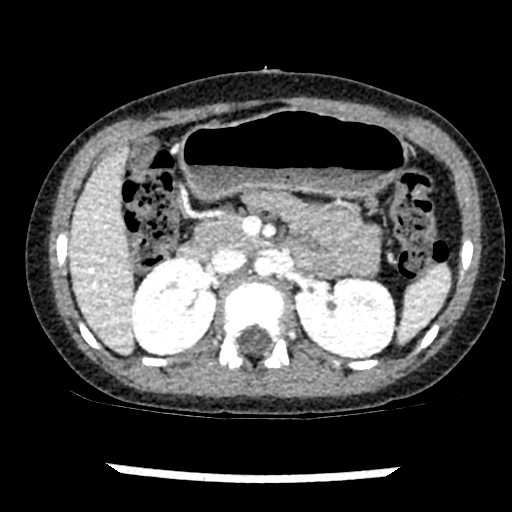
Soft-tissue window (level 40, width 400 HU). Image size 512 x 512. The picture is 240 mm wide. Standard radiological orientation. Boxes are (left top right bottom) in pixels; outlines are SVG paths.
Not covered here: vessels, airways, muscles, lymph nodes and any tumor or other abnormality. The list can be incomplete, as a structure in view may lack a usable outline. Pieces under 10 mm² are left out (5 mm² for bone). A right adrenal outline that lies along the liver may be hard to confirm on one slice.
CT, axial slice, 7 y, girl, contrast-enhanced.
On this slice:
| Organ or tissue | Where |
|---|---|
| Vertebral canal | (243 330 267 355) |
| Liver | outline M121 147L128 151L119 178V213L133 283L129 325L134 350L128 355L110 349L85 321L74 295L69 253L71 221L78 197L98 164Z |
| Gallbladder | (129 137 157 170) |
| Spleen | outline M441 266L445 267L451 276V286L445 301L424 327L403 344L396 345V333L406 289Z |
| Stomach | outline M283 107L306 108L382 124L403 140L407 150L406 162L381 190L364 197L253 186L215 200L198 199L179 165V150L185 135L198 126L226 125Z |
| Pancreas | outline M231 213H235L241 218L240 228L245 234L256 235L262 239L264 245L260 249L251 253L232 247H222L214 250L206 242L200 239H195L192 236L194 228L202 220L225 218Z |
| Duodenum | (177 240 211 261); (284 236 304 258) |
| Small bowel | outline M248 189L282 191L302 200H315L323 204L324 211L342 207L353 212L360 225L379 226L382 244L376 277L342 276L332 280L299 267L296 261L306 252L305 245L288 232V226L282 220H264L251 213L241 199Z |
| Large bowel | outline M160 148L169 150L176 159L174 180L179 214L177 245L170 255L139 276L132 268L126 246L120 201L121 177L127 167L135 172L144 170Z; outline M410 167L418 168L433 178L434 190L428 195L434 202L437 228L450 247V259L447 262L436 265L414 281L404 279L396 270L395 260L400 251V244L394 236V222L390 217L395 180Z |
| Right kidney | outline M172 258H188L201 265L209 279L216 305L211 323L198 341L177 353L155 354L145 349L134 334L132 306L135 294L148 273L159 263Z |
| Left kidney | outline M345 278L380 283L394 303L395 321L391 339L385 348L369 357H342L327 351L309 337L298 316L296 294L314 290L334 293L336 282Z |
| Bone | (56 234 67 264); (80 324 98 347); (142 358 166 366); outline M253 282L271 286L282 295L283 310L277 319L279 333L275 337L284 341L288 363H282L277 368L268 367L264 363L272 354L277 343L270 333L257 323L247 325L234 338L236 355L241 358L242 362L237 367L230 368L227 363L223 365L219 361L221 346L227 333L224 328L226 323L225 300L243 283Z; (350 360 376 369); (420 325 438 347); (461 241 472 269) |
| Body surface (skin) | outline M257 69L339 76L419 102L446 119L466 139L484 165L499 202L506 234L507 257L501 286L491 315L476 341L448 373L424 391L377 407L344 413L246 418L158 409L118 400L90 385L69 366L42 328L28 291L26 238L40 188L64 149L95 121L133 100L185 82Z |